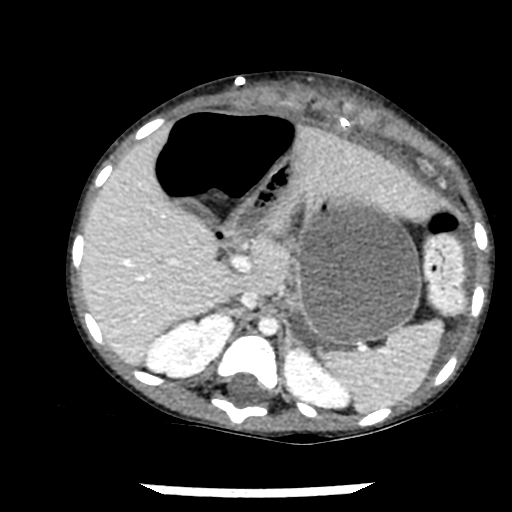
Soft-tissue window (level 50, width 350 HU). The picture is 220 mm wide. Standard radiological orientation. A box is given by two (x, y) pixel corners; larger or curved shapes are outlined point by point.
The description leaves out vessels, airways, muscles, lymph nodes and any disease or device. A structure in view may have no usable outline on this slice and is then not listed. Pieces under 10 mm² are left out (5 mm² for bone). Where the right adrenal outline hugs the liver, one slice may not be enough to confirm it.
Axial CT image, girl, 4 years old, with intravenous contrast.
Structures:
- Vertebral canal: (227, 373)-(264, 406)
- Liver: outline (170, 121) (152, 162) (153, 178) (168, 200) (209, 226) (214, 235) (217, 258) (241, 275) (247, 274) (252, 267) (252, 241) (288, 191) (298, 132) (305, 124) (378, 152) (448, 203) (429, 213) (422, 223) (417, 223) (349, 189) (332, 188) (314, 194) (289, 225) (289, 270) (275, 293) (264, 295) (252, 290) (244, 291) (219, 307) (178, 321) (151, 339) (141, 362) (131, 365) (110, 348) (88, 301) (83, 277) (85, 237) (92, 208) (117, 165) (131, 149); area 57.5 cm²
- Gallbladder: (175, 199)-(216, 226)
- Spleen: outline (432, 319) (439, 320) (443, 328) (419, 387) (397, 403) (360, 413) (352, 402) (350, 391) (328, 369) (323, 356) (330, 352) (363, 352) (381, 348) (393, 332); area 11.4 cm²
- Stomach: outline (290, 157) (292, 158) (291, 175) (285, 193) (261, 230) (249, 242) (242, 243) (237, 238) (232, 226) (238, 213) (270, 175); outline (334, 189) (369, 198) (392, 214) (406, 229) (419, 259) (420, 289) (412, 316) (384, 335) (358, 343) (337, 343) (319, 337) (307, 326) (298, 305) (295, 256) (306, 206) (315, 195); area 32.9 cm²
- Duodenum: (214, 226)-(240, 247)
- Large bowel: outline (197, 109) (282, 114) (295, 121) (295, 136) (283, 159) (244, 199) (236, 202) (208, 197) (170, 199) (156, 179) (155, 161) (174, 121) (183, 113); outline (450, 204) (463, 217) (475, 259) (475, 276) (467, 310) (455, 322) (426, 307) (420, 256) (427, 217); area 28.3 cm²
- Right adrenal: (227, 306)-(246, 321)
- Left adrenal: (284, 325)-(304, 353)
- Right kidney: outline (212, 313) (227, 314) (233, 321) (234, 328) (221, 351) (201, 371) (188, 377) (172, 378) (164, 373) (151, 371) (145, 366) (144, 355) (155, 338) (186, 320) (198, 320); area 7.2 cm²
- Left kidney: outline (296, 347) (307, 349) (349, 391) (351, 397) (346, 407) (340, 410) (319, 407) (298, 399) (287, 390) (283, 371) (284, 358) (288, 351); area 5.0 cm²
- Bone: (72, 236)-(83, 266); (85, 314)-(102, 342); (96, 166)-(111, 186); (135, 372)-(162, 385); (136, 119)-(162, 139); outline (214, 399) (225, 400) (238, 409) (246, 407) (260, 407) (264, 408) (266, 412) (264, 415) (248, 416) (239, 423) (237, 423) (232, 421) (224, 410) (213, 404) (212, 400); (218, 336)-(277, 388); (297, 403)-(316, 416); (360, 407)-(390, 425); (435, 358)-(456, 384); (471, 287)-(483, 315); (474, 223)-(486, 249)
- Body surface (skin): outline (282, 70) (320, 72) (353, 80) (383, 95) (421, 122) (459, 157) (472, 179) (491, 227) (495, 258) (491, 298) (479, 338) (467, 363) (448, 389) (423, 411) (392, 427) (357, 437) (261, 439) (200, 427) (167, 415) (126, 389) (98, 363) (83, 342) (68, 304) (66, 252) (72, 220) (90, 173) (111, 144) (144, 115) (192, 88) (228, 76)